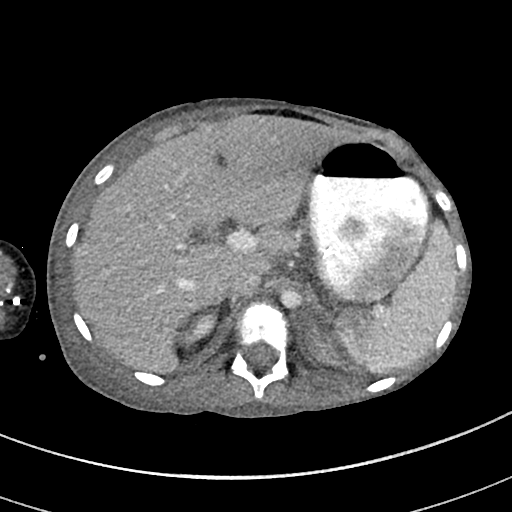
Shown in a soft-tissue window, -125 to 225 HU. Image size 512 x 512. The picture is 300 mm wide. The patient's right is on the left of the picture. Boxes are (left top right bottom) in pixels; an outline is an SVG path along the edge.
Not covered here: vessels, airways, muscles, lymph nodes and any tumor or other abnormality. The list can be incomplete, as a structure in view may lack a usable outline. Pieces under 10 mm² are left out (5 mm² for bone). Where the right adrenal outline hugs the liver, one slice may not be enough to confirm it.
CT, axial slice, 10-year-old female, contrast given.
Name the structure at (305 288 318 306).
Left adrenal gland.
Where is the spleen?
Outline M438 218L447 228L455 251L457 277L451 309L431 349L423 357L394 373L371 374L364 368V355L355 336L336 325L334 318L350 306L364 308L376 317L383 315L399 286L421 259L430 227Z; 29.8 cm².
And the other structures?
- Liver: outline M252 115L308 122L355 137L328 147L313 162L289 225L294 247L276 262L273 272L260 275L248 271L233 275L229 287L216 301L197 307L183 320L172 343L176 370L158 373L128 366L102 347L84 320L76 298V253L94 202L128 167L155 147L218 122Z with a hole M197 221L210 226L209 240H196L190 236L189 229Z; 134.6 cm²
- Right kidney: outline M208 311H217L219 314L218 322L215 328L204 339L192 346L184 347L180 345L178 342V338L181 331L199 315Z; 3.1 cm²
- Gallbladder: (191 224 209 239)
- Right adrenal gland: (218 291 239 309)
- Spinal canal: (245 342 278 369)
- Stomach: outline M351 140H368L390 151L420 178L431 207V221L420 256L390 294L368 303L342 301L322 285L308 261L302 230V204L314 164L325 151Z; 56.3 cm²
- Left kidney: (305 325 362 368); 6.6 cm²
- Bones: (66 225 77 244); (74 316 90 338); (96 167 111 183); (136 372 162 385); outline M262 304L276 310L283 320L285 329L283 351L286 373L282 377L271 381L263 389L262 394L257 396L250 382L237 374L232 366L236 357L240 356L247 370L259 379L268 375L280 358V352L264 339H257L251 342H247L244 339L243 320L246 311L252 306Z; (369 378 393 391); (436 193 449 209); (437 323 451 345); (456 246 465 267)
- Skin surface: outline M231 96L269 98L315 106L389 128L416 150L453 199L471 258L467 304L444 352L401 389L362 403L285 417L240 419L213 413H150L131 409L105 397L75 375L62 354L47 308L41 300L24 327L16 335L1 340V240L17 248L39 272L45 264L54 223L68 191L85 166L106 145L132 125L170 106Z